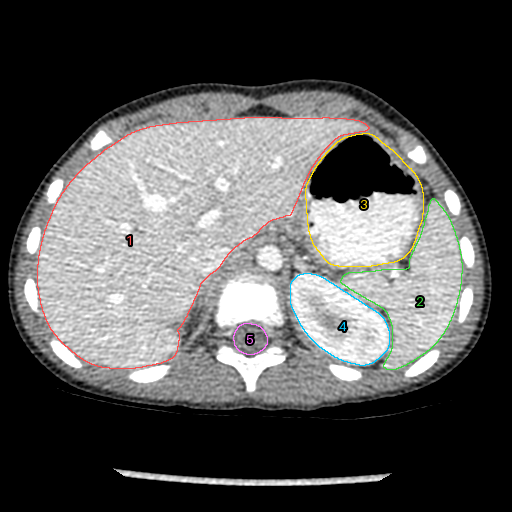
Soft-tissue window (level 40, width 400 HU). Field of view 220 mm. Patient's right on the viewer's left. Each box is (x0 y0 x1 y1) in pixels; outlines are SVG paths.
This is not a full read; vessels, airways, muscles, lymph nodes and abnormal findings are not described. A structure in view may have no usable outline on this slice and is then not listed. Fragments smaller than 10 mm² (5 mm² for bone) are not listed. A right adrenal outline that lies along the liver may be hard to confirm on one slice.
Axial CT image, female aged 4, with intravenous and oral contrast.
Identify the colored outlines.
1: liver
2: spleen
3: stomach
4: left kidney
5: vertebral canal
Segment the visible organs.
| Label | Position |
|---|---|
| Vertebral canal | outline M243 323L256 324L264 330L267 336V344L259 352L254 354H246L239 351L234 345V332L237 327Z |
| Liver | outline M244 117L346 118L359 120L369 128L336 138L311 168L291 214L269 221L256 234L236 246L200 284L187 316L177 330L178 346L172 358L142 367L109 368L91 364L77 356L50 329L37 287L42 237L61 193L87 163L131 132L176 122Z |
| Spleen | outline M432 198L448 215L459 244L462 273L457 303L447 328L429 350L406 365L386 369L383 364L392 347V326L387 313L340 280L348 272L407 268Z |
| Stomach | outline M362 133L377 137L415 173L423 192L422 220L413 246L403 258L371 266H338L328 263L312 243L307 224L305 188L318 162L337 141Z |
| Left kidney | outline M303 273L325 278L384 318L389 330V345L378 359L365 365L343 361L319 347L307 335L290 304V283Z |
| Bone | (24 279 38 311); (26 227 40 253); (47 179 62 202); (51 340 81 367); (91 130 111 149); (132 365 168 383); outline M230 280L236 282L240 281L242 283L250 282L261 286L267 284L273 290V298L270 301L276 309L272 314L274 316L279 314L281 323L271 319H269L268 322L251 318L238 322L232 320L228 324L220 325L217 321L219 311L218 303L223 293L222 290L232 282L229 281Z; outline M223 347L230 348L234 352L241 354L246 358H253L262 353H266L270 348L275 347L280 350L278 353L285 358L282 362L278 364L265 367L260 372L255 381V388L252 391H248L246 382L239 371L234 366L224 363L217 358L219 351Z; (332 366 357 378); (405 350 438 376); (408 146 426 163); (444 190 460 214); (458 288 472 322); (459 237 474 267) |
| Body surface (skin) | outline M299 79L346 82L377 95L427 138L463 188L483 233L491 276L487 317L475 345L465 358L438 380L409 393L305 411L201 410L125 403L82 391L45 368L26 346L14 323L8 295V266L22 214L57 159L101 116L122 104L160 90L194 83L260 85Z |